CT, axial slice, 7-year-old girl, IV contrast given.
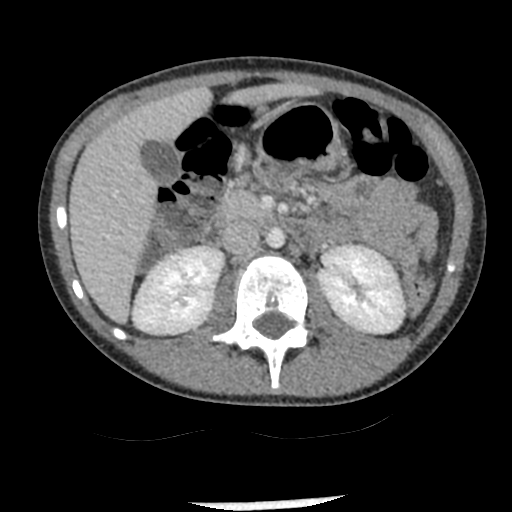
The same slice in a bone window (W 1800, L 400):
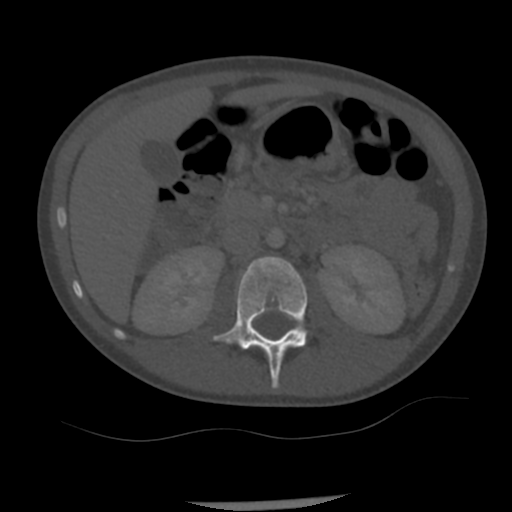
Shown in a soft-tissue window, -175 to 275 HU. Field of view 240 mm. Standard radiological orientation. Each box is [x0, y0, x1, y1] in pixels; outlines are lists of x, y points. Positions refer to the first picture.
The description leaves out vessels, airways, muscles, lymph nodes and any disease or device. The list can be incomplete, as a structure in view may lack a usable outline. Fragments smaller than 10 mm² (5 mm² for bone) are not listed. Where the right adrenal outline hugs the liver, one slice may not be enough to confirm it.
Outlined structures:
| Organ or tissue | Where |
|---|---|
| Spinal canal | [255, 310, 289, 339] |
| Liver | outline 196,87 205,87 212,93 209,107 187,122 171,139 147,136 139,141 136,148 138,163 154,184 155,194 149,225 133,270 127,320 121,325 98,307 78,270 69,215 74,170 88,144 113,121 144,104; outline 278,82 310,85 320,88 323,93 277,97 259,104 250,104 237,101 223,101 221,99 226,94 243,87 |
| Gallbladder | [138, 138, 179, 185] |
| Stomach | outline 305,101 321,104 335,120 342,145 342,159 336,171 322,172 306,167 275,166 257,154 258,135 269,119 280,111 |
| Pancreas | [220, 189, 261, 214] |
| Duodenum | outline 217,212 254,217 276,213 291,218 307,219 312,222 319,232 320,242 314,251 308,252 302,249 279,225 273,225 265,229 246,222 232,220 223,228 221,246 202,243 201,239 208,220 212,214 |
| Small intestine | outline 239,142 244,142 257,160 270,167 306,169 319,180 330,183 359,173 371,178 393,176 416,184 419,188 417,200 433,207 439,214 438,245 431,267 401,273 382,252 359,241 323,246 322,234 307,217 323,200 309,183 300,185 292,200 274,199 246,186 230,187 |
| Large intestine | outline 216,103 242,104 252,112 251,122 237,139 219,207 207,216 196,243 166,254 142,275 137,275 138,259 154,218 157,187 170,186 182,173 180,156 170,142; outline 344,95 366,100 407,123 430,155 430,168 424,179 409,182 393,174 372,176 355,167 342,128 329,106 333,98; [401, 271, 435, 321] |
| Right kidney | outline 193,246 218,250 225,257 206,320 178,334 154,335 140,331 132,323 131,314 141,283 164,258 |
| Left kidney | outline 345,243 358,243 372,248 383,255 397,272 405,316 393,332 370,334 358,331 332,311 318,281 317,272 322,263 320,254 327,248 |
| Bones | [57, 207, 66, 227]; [72, 280, 82, 298]; [114, 329, 125, 338]; outline 264,256 279,257 289,262 299,274 307,294 302,323 307,331 306,342 299,347 289,346 284,351 278,386 275,388 272,387 268,357 263,349 259,346 243,349 235,341 227,343 213,339 215,335 233,327 241,275 253,260 with a hole 274,309 296,322 293,328 276,340 261,334 252,323 263,313; [448, 265, 453, 271] |
| Skin surface | outline 235,56 317,61 348,68 390,84 433,111 458,138 476,170 485,204 486,231 481,271 471,298 457,323 433,353 401,380 375,394 335,405 260,406 203,401 171,393 126,371 93,345 68,316 50,283 39,241 38,202 46,165 68,126 95,100 122,84 180,64 |